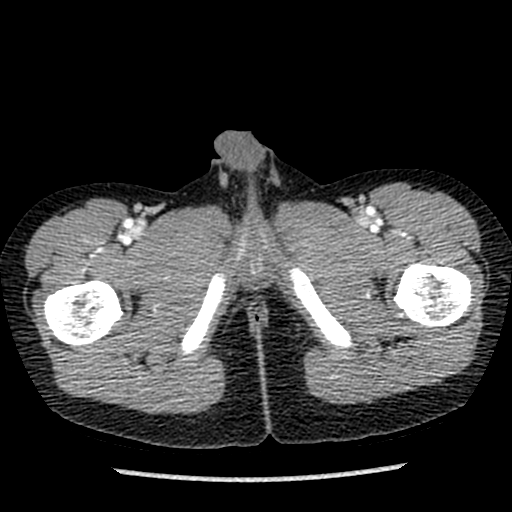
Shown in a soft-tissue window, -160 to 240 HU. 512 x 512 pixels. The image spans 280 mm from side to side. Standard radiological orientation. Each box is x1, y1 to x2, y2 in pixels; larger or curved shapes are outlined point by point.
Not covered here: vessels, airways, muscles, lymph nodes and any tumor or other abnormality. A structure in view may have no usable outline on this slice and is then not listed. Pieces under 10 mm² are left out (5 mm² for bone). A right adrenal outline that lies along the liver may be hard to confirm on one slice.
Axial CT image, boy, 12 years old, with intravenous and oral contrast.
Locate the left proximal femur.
Outline [414, 265, 450, 268, 468, 279, 469, 300, 458, 318, 442, 325, 421, 323, 412, 319, 395, 300, 404, 272].
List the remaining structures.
- Right proximal femur: outline [92, 281, 103, 282, 113, 290, 122, 313, 106, 333, 91, 342, 74, 344, 61, 340, 52, 331, 46, 317, 48, 299, 64, 288]
- Other bones: outline [216, 274, 222, 275, 221, 277, 224, 284, 220, 300, 212, 314, 203, 339, 198, 344, 200, 346, 190, 352, 185, 353, 182, 348, 184, 336, 188, 330, 187, 329, 193, 323, 197, 316, 202, 306, 203, 299, 208, 290, 209, 284]; outline [294, 268, 299, 269, 306, 275, 320, 301, 348, 333, 350, 338, 350, 344, 348, 346, 340, 346, 332, 343, 321, 331, 312, 315, 296, 294, 294, 282, 291, 277, 291, 270]
- Skin surface: outline [229, 131, 251, 134, 283, 160, 320, 181, 330, 182, 369, 170, 388, 168, 435, 170, 464, 183, 488, 206, 510, 233, 510, 299, 485, 368, 460, 406, 416, 427, 354, 441, 317, 444, 267, 442, 212, 450, 158, 447, 99, 433, 68, 421, 52, 409, 26, 368, 1, 298, 1, 244, 30, 208, 65, 188, 98, 182, 126, 182, 160, 190, 177, 188, 207, 168, 216, 141]